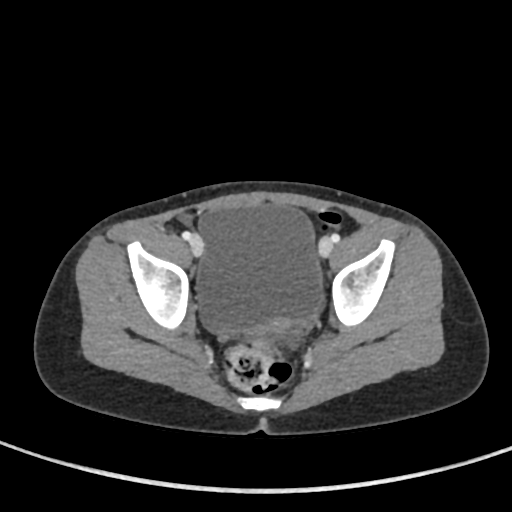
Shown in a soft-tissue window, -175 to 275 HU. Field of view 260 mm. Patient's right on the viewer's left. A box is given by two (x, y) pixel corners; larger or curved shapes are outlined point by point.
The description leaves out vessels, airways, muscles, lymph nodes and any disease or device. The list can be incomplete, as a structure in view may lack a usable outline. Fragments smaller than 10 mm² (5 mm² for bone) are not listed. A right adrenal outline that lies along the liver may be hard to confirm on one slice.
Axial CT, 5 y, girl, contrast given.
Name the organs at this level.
Urinary bladder, rectum, uterus and cervix and large intestine.
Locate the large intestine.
At (317, 209)-(344, 232).
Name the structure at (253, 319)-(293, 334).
Uterus and cervix.
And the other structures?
- Urinary bladder: outline (252, 204) (288, 206) (308, 218) (320, 266) (320, 302) (312, 314) (302, 319) (279, 316) (242, 331) (213, 332) (203, 325) (198, 305) (198, 274) (204, 251) (198, 222) (211, 210)
- Rectum: outline (246, 338) (270, 338) (277, 340) (282, 345) (284, 356) (294, 368) (292, 378) (284, 386) (267, 394) (255, 395) (244, 392) (228, 382) (222, 367) (222, 356) (229, 347) (235, 346)
- Bones: outline (135, 241) (139, 242) (149, 254) (181, 268) (187, 277) (186, 311) (183, 319) (173, 328) (158, 323) (150, 315) (140, 297) (127, 249) (128, 245); (239, 398)-(280, 410); outline (383, 239) (391, 241) (394, 244) (394, 250) (382, 292) (373, 309) (363, 320) (354, 325) (346, 325) (339, 319) (335, 311) (332, 295) (334, 278) (346, 266) (374, 251)
- Skin surface: outline (235, 181) (290, 181) (326, 186) (389, 204) (425, 223) (457, 260) (483, 316) (488, 337) (488, 362) (475, 391) (450, 409) (422, 419) (364, 431) (311, 437) (218, 437) (153, 429) (88, 413) (56, 396) (38, 373) (34, 359) (34, 332) (48, 286) (70, 248) (91, 227) (116, 212) (194, 188)